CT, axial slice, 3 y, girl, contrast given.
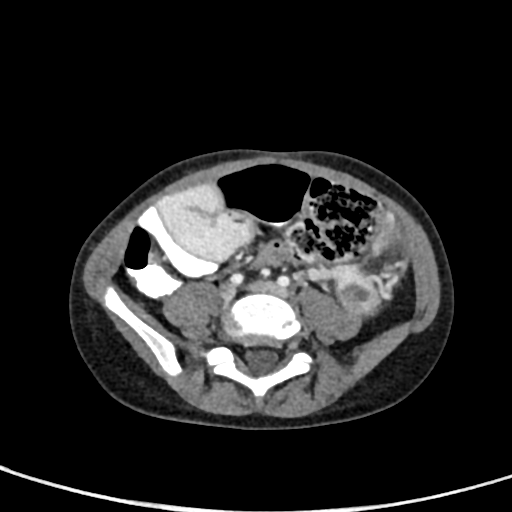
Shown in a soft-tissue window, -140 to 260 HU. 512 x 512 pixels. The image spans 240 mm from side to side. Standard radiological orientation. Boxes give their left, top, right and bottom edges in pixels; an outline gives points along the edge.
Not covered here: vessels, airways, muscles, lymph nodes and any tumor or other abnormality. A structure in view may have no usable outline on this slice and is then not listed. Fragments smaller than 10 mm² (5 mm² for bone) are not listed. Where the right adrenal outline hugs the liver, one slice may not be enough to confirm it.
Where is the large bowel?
Outline (135, 225) (140, 226) (152, 235) (163, 263) (183, 281) (181, 287) (165, 300) (151, 299) (139, 292) (130, 283) (125, 273) (123, 252) (130, 231); outline (265, 162) (294, 166) (380, 200) (386, 211) (364, 254) (359, 259) (340, 263) (287, 261) (280, 267) (251, 269) (251, 261) (271, 240) (274, 230) (242, 211) (226, 208) (214, 181) (224, 174).
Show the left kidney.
Outline (339, 265) (356, 266) (363, 270) (370, 278) (381, 301) (381, 309) (377, 314) (371, 317) (360, 316) (350, 312) (344, 307) (338, 297) (335, 284) (334, 271); outline (388, 224) (393, 225) (399, 231) (399, 239) (397, 243) (385, 253) (379, 256) (375, 256) (372, 250) (373, 242) (380, 230).
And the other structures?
Small bowel: outline (206, 183) (211, 183) (216, 189) (225, 210) (239, 212) (256, 222) (257, 226) (254, 238) (235, 250) (216, 272) (194, 279) (178, 272) (170, 264) (156, 237) (135, 220) (160, 198)
Bone: outline (108, 288) (113, 289) (124, 305) (137, 318) (171, 343) (174, 349) (175, 358) (181, 369) (178, 373) (175, 375) (168, 373) (162, 367) (156, 355) (145, 340) (124, 319) (105, 304) (105, 295); outline (219, 347) (227, 348) (233, 356) (235, 368) (252, 379) (265, 377) (278, 372) (284, 368) (297, 353) (307, 354) (311, 361) (308, 363) (309, 368) (307, 371) (284, 379) (270, 386) (262, 395) (256, 395) (245, 384) (214, 372) (215, 366) (208, 362) (206, 355) (214, 348); outline (255, 294) (271, 295) (284, 301) (293, 311) (295, 319) (299, 323) (299, 329) (284, 339) (278, 339) (267, 334) (238, 334) (238, 331) (242, 328) (234, 319) (232, 308) (237, 301)
Body surface (skin): outline (220, 150) (256, 150) (272, 155) (321, 150) (350, 156) (398, 182) (425, 209) (441, 239) (451, 271) (453, 319) (435, 366) (404, 399) (378, 413) (342, 423) (254, 431) (181, 423) (145, 415) (113, 399) (92, 376) (74, 341) (68, 313) (70, 280) (82, 245) (100, 222) (151, 176) (187, 158)